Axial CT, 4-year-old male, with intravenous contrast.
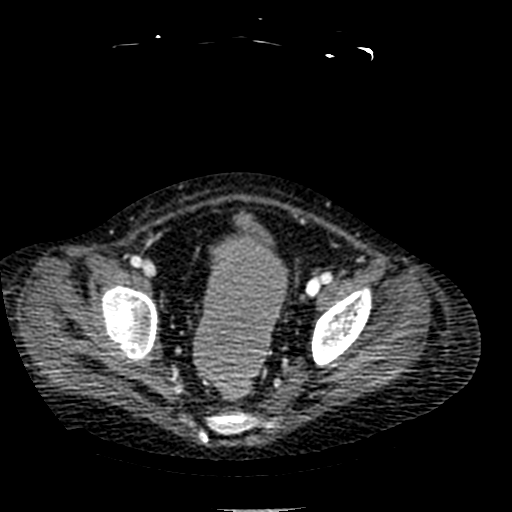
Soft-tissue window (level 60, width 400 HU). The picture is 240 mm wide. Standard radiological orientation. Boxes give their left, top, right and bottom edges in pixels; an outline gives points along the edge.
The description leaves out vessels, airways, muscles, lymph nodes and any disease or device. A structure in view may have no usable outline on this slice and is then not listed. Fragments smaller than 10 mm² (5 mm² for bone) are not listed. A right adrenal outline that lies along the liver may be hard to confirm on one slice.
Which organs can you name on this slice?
Large intestine, urinary bladder and rectum.
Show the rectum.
Outline (249, 246) (264, 248) (281, 260) (287, 286) (263, 365) (250, 380) (251, 389) (242, 398) (228, 402) (196, 370) (192, 357) (193, 339) (202, 318) (206, 284) (212, 270) (232, 253).
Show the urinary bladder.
Outline (242, 211) (251, 214) (265, 227) (273, 241) (272, 244) (267, 243) (246, 232) (241, 231) (234, 225) (233, 217) (237, 213).
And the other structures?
Large intestine: outline (234, 235) (247, 236) (255, 241) (254, 243) (244, 245) (235, 249) (216, 263) (211, 264) (209, 257) (211, 248) (218, 241)
Skeleton: outline (117, 286) (144, 294) (155, 309) (157, 320) (153, 344) (145, 355) (137, 359) (129, 357) (120, 347) (120, 344) (107, 333) (102, 298) (106, 292); left=202, top=435, right=206, bottom=441; left=210, top=414, right=256, bottom=432; outline (364, 289) (369, 291) (370, 307) (362, 329) (343, 352) (331, 361) (320, 365) (312, 354) (312, 339) (317, 321) (338, 302) (354, 292)
Outer skin contour: outline (233, 171) (270, 174) (307, 186) (446, 275) (469, 302) (480, 333) (479, 358) (466, 384) (434, 409) (367, 438) (313, 453) (248, 461) (210, 461) (148, 453) (106, 441) (65, 423) (41, 394) (18, 349) (1, 302) (1, 257) (34, 243) (89, 230) (136, 200) (166, 186) (198, 176)